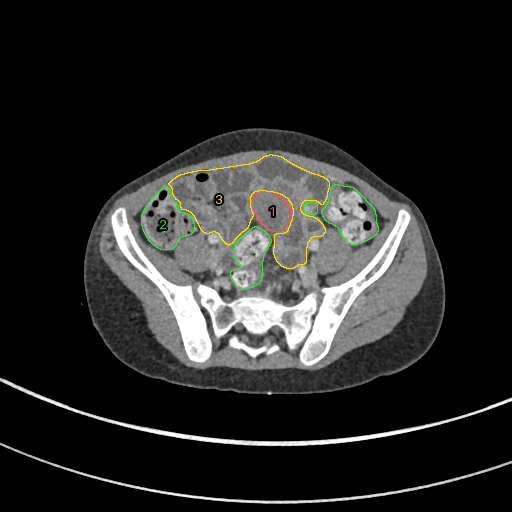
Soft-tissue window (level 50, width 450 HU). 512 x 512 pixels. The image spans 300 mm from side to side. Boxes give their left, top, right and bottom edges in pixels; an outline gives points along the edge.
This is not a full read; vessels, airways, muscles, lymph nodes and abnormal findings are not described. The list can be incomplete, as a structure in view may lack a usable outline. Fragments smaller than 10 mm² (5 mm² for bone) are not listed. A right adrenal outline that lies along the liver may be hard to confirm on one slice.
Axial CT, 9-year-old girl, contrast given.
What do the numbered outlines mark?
1: bladder
2: large bowel
3: small bowel
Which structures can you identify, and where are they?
The small bowel is at outline (269, 154) (281, 156) (329, 181) (323, 204) (315, 200) (305, 200) (301, 204) (301, 211) (317, 218) (325, 232) (310, 239) (306, 262) (293, 268) (281, 266) (273, 254) (274, 234) (285, 232) (292, 219) (292, 205) (286, 197) (272, 191) (255, 191) (250, 197) (253, 216) (249, 225) (228, 245) (216, 232) (205, 233) (200, 229) (194, 216) (181, 209) (168, 184) (180, 174) (248, 164). Large bowel: outline (163, 186) (167, 186) (170, 189) (171, 197) (178, 205) (179, 211) (187, 213) (194, 223) (194, 230) (191, 234) (181, 237) (172, 249) (166, 250) (153, 245) (146, 237) (141, 225) (141, 214) (145, 206); outline (254, 226) (264, 230) (269, 235) (271, 242) (263, 256) (262, 277) (260, 282) (252, 287) (241, 289) (235, 285) (230, 275) (231, 270) (240, 266) (233, 256) (234, 244) (241, 236); left=303, top=202, right=317, bottom=214; outline (334, 184) (353, 187) (374, 208) (378, 231) (371, 238) (361, 243) (351, 244) (345, 240) (336, 226) (324, 219) (321, 211) (328, 201) (330, 189). Bladder at outline (258, 193) (275, 194) (282, 197) (287, 202) (290, 208) (290, 216) (287, 226) (283, 230) (270, 230) (260, 222) (254, 211) (252, 201) (254, 195). Bone: outline (119, 208) (123, 208) (125, 211) (127, 224) (138, 247) (158, 272) (172, 284) (191, 287) (193, 298) (205, 320) (205, 328) (211, 343) (209, 356) (204, 361) (199, 362) (189, 358) (177, 320) (165, 296) (120, 249) (111, 219); outline (200, 285) (215, 290) (225, 304) (220, 305) (214, 312) (216, 325) (220, 329) (225, 328) (236, 318) (234, 310) (228, 304) (245, 297) (264, 298) (290, 308) (299, 304) (308, 295) (314, 294) (316, 306) (309, 317) (309, 329) (292, 348) (286, 339) (285, 330) (277, 324) (258, 333) (249, 330) (239, 320) (225, 333) (218, 336) (214, 331) (210, 312) (201, 302) (202, 296) (198, 292) with a hole (291, 309) (295, 310) (295, 323) (288, 329) (280, 323) (280, 317) (284, 311); outline (234, 337) (240, 343) (244, 344) (249, 348) (255, 350) (262, 347) (266, 348) (264, 351) (258, 353) (255, 356) (252, 356) (244, 349) (235, 348) (230, 344) (231, 339); outline (400, 210) (407, 212) (410, 218) (390, 264) (352, 302) (334, 334) (327, 353) (315, 363) (306, 365) (300, 359) (300, 353) (312, 332) (314, 321) (322, 304) (325, 295) (322, 289) (347, 282) (374, 258) (393, 229). Body surface (skin) at outline (247, 128) (290, 130) (329, 142) (402, 193) (420, 211) (441, 263) (445, 302) (437, 335) (415, 362) (394, 374) (356, 387) (318, 395) (278, 397) (191, 389) (167, 383) (129, 367) (103, 341) (90, 317) (84, 286) (86, 246) (103, 206) (122, 187) (188, 148) (219, 134).